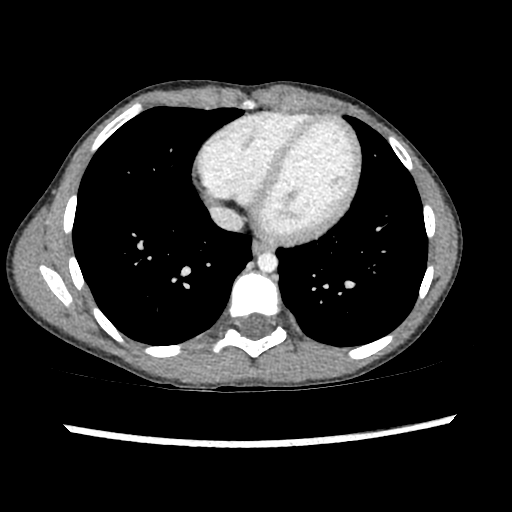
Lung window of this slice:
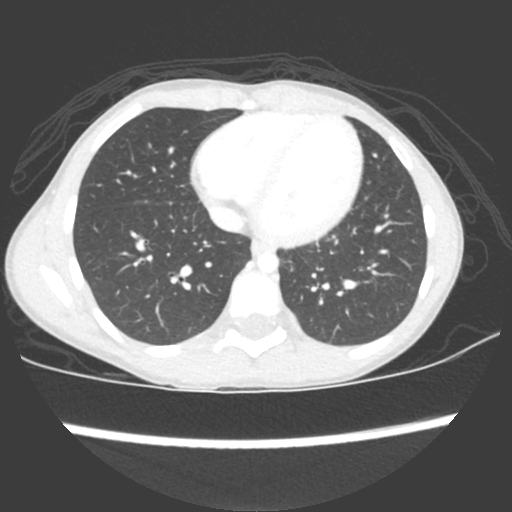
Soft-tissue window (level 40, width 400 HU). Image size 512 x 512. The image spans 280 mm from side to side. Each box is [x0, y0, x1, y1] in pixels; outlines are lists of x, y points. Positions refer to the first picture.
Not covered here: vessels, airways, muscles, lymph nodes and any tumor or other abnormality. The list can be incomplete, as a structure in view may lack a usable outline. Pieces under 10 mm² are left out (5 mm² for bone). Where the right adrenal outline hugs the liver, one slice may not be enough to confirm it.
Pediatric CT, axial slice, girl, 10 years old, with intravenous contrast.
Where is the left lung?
Outline 349,118 356,118 374,130 409,173 421,203 427,255 413,306 399,324 366,343 333,345 307,335 286,306 280,290 280,258 276,253 280,248 287,250 311,242 317,245 352,207 362,177 364,156 with a hole 345,279 355,281 356,286 346,290 343,287.
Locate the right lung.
Outline 161,106 206,111 236,108 241,111 200,143 191,160 189,182 218,228 248,236 251,240 251,258 231,282 229,296 217,318 206,329 168,345 134,339 104,314 84,278 72,236 80,183 98,149 129,120 with a hole 140,237 145,248 142,252 135,246 with a hole 186,264 192,272 173,284 169,279.
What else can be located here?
- Vertebral canal: [238, 313, 271, 340]
- Heart: outline 259,111 336,114 357,137 361,167 353,197 337,221 304,243 281,245 259,237 253,232 248,215 238,202 229,200 220,205 210,205 196,186 193,165 202,146 233,120
- Esophagus: [252, 238, 269, 257]
- Bone: outline 40,266 45,266 49,268 61,278 68,293 71,296 71,301 67,305 50,289 40,271; [63, 196, 76, 232]; [69, 257, 83, 289]; outline 136,104 139,105 139,110 133,116 122,123 95,149 92,149 94,141 101,131 111,121; outline 95,308 100,311 115,328 122,339 121,341 118,341 112,337 98,323 94,315; [146, 345, 179, 357]; outline 278,327 280,327 285,332 285,338 278,344 269,347 255,357 251,356 240,347 234,345 225,345 221,347 218,351 214,351 214,348 217,343 225,337 228,330 230,329 235,330 241,337 245,337 251,340 258,340 270,335; [230, 273, 277, 316]; outline 387,336 391,336 391,340 380,350 367,357 356,359 349,354 350,351 353,349 369,344; [390, 137, 412, 169]; [420, 266, 433, 297]; [424, 206, 435, 236]
- Body surface (skin): outline 177,80 235,84 291,81 337,90 374,111 420,153 453,203 461,229 461,255 445,299 427,327 409,346 376,369 337,383 297,389 226,387 194,391 137,377 60,339 25,312 14,297 6,275 6,256 17,228 74,145 105,113 139,90